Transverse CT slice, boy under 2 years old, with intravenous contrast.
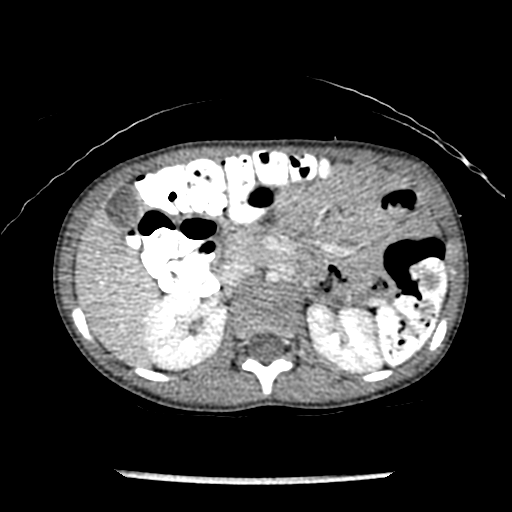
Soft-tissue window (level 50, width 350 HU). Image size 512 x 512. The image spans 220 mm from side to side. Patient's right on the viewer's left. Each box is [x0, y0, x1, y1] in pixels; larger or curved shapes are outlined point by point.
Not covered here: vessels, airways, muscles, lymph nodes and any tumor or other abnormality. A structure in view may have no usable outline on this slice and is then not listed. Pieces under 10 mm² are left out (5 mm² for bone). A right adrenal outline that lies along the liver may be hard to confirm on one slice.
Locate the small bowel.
Outline 338,163 377,168 413,182 442,233 432,231 420,236 410,234 387,239 379,249 377,261 390,291 384,295 371,293 350,306 331,305 305,288 300,279 309,275 313,260 298,248 294,235 280,230 272,230 261,238 246,230 227,237 221,234 220,217 245,202 256,185 280,187 328,181.
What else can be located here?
- Liver: outline 112,188 103,205 103,214 121,233 121,243 137,254 139,263 160,294 142,321 142,347 151,364 149,368 126,363 105,347 90,328 76,294 75,264 80,238 90,217
- Gallbladder: [105, 184, 139, 228]
- Large bowel: outline 257,149 323,155 331,161 333,170 327,179 283,185 257,183 244,201 230,207 218,218 220,253 213,269 219,278 219,289 202,297 191,290 163,292 158,286 158,279 146,270 140,259 143,250 129,247 124,242 123,232 137,225 142,211 140,196 130,181 165,165 204,157 217,159 250,154; outline 428,234 439,236 447,245 447,295 437,324 425,344 403,363 390,367 378,346 374,313 366,299 369,296 386,297 392,293 391,284 380,267 383,247 395,238 416,239
- Right kidney: outline 182,292 195,293 204,306 224,308 226,319 215,353 187,369 174,371 159,367 148,358 144,348 143,329 146,316 155,303
- Duodenum: outline 220,235 230,249 245,245 255,245 290,256 306,254 312,261 311,269 306,275 301,276 292,265 282,261 264,264 239,264 228,262 224,263 220,267 221,271 218,274 215,266 223,251 219,239
- Vertebral canal: [251, 334, 281, 361]
- Left kidney: outline 312,304 323,306 335,314 347,307 368,312 373,317 375,342 382,359 380,368 362,373 350,372 323,356 313,343 308,325 307,313
- Bone: [72, 308, 90, 338]; [136, 368, 168, 381]; outline 248,359 253,359 263,366 268,366 277,359 284,359 290,362 292,365 289,369 279,372 271,382 270,391 268,393 264,393 258,377 252,371 246,370 242,367 242,364; [364, 371, 391, 381]; [430, 320, 446, 349]
- Body surface (skin): outline 277,139 370,142 409,152 434,170 457,209 468,261 465,306 445,354 428,373 409,386 342,410 262,407 223,415 200,415 150,402 111,381 79,350 63,323 54,296 56,241 75,199 109,168 159,148 200,140